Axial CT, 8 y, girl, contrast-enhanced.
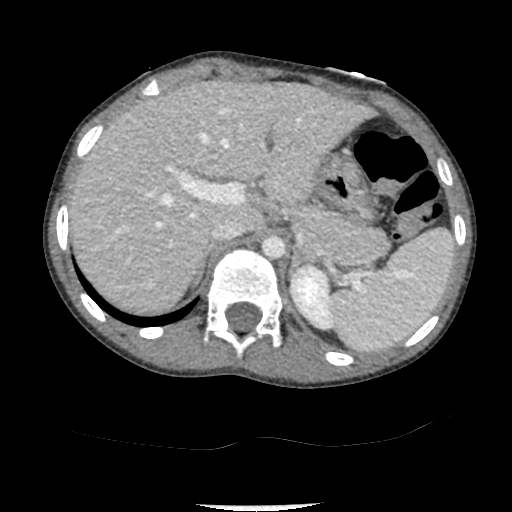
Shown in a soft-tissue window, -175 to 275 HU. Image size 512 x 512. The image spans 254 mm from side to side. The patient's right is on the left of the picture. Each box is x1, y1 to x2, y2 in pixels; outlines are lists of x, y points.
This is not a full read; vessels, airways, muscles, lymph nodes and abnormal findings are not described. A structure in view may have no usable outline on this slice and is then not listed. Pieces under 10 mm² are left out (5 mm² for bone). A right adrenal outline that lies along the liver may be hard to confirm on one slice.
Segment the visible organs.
[{"structure": "liver", "location": ["outline [201, 81, 298, 82, 379, 113, 360, 121, 327, 151, 319, 161, 305, 194, 287, 213, 243, 235, 209, 243, 184, 293, 171, 307, 154, 312, 130, 311, 105, 298, 76, 261, 70, 230, 73, 189, 92, 148, 120, 114, 143, 100]"]},
{"structure": "right lung", "location": ["outline [82, 278, 104, 302, 106, 302, 112, 308, 130, 316, 136, 316, 138, 318, 155, 318, 157, 316, 165, 316, 167, 314, 177, 312, 188, 305, 190, 305, 191, 307, 183, 316, 170, 323, 164, 323, 162, 325, 133, 325, 131, 323, 127, 323, 115, 317, 105, 309, 103, 309, 86, 290, 82, 282]"]},
{"structure": "right adrenal gland", "location": ["outline [206, 250, 208, 251, 208, 254, 202, 276, 197, 286, 191, 289, 190, 286, 198, 271]"]},
{"structure": "spinal canal", "location": ["x1=226 y1=301 x2=261 y2=332"]},
{"structure": "left adrenal gland", "location": ["outline [291, 245, 293, 245, 301, 254, 310, 257, 316, 261, 305, 261, 297, 265, 292, 271, 289, 281, 287, 281, 287, 272, 292, 260]"]},
{"structure": "left kidney", "location": ["x1=291 y1=266 x2=333 y2=329"]},
{"structure": "pancreas", "location": ["outline [304, 203, 317, 204, 351, 222, 383, 230, 390, 241, 389, 251, 379, 259, 364, 265, 345, 266, 336, 263, 295, 224, 293, 213, 299, 205]"]},
{"structure": "stomach", "location": ["outline [334, 151, 346, 155, 359, 168, 375, 208, 376, 219, 374, 222, 366, 222, 353, 217, 327, 204, 318, 195, 315, 188, 320, 168, 328, 155]"]},
{"structure": "spleen", "location": ["outline [434, 228, 448, 230, 454, 240, 449, 275, 435, 308, 412, 333, 394, 345, 371, 352, 349, 348, 334, 329, 334, 293, 340, 288, 360, 285, 402, 245]"]},
{"structure": "large intestine", "location": ["outline [367, 126, 412, 135, 427, 153, 429, 164, 442, 185, 439, 198, 445, 209, 442, 218, 399, 244, 390, 237, 388, 212, 392, 199, 374, 193, 363, 170, 349, 152, 355, 136]"]},
{"structure": "skeleton", "location": ["x1=56 y1=206 x2=68 y2=249", "x1=78 y1=126 x2=102 y2=156", "x1=81 y1=294 x2=104 y2=321", "x1=140 y1=327 x2=162 y2=338", "x1=143 y1=80 x2=158 y2=95", "outline [235, 250, 251, 251, 268, 261, 273, 269, 277, 292, 281, 299, 281, 308, 277, 316, 277, 346, 274, 345, 271, 334, 260, 336, 256, 331, 263, 313, 258, 305, 246, 300, 229, 303, 224, 310, 228, 324, 226, 330, 240, 344, 250, 336, 254, 338, 239, 354, 231, 342, 216, 335, 212, 330, 207, 331, 208, 294, 215, 268, 227, 254]", "x1=326 y1=351 x2=352 y2=366", "x1=406 y1=316 x2=437 y2=345", "x1=438 y1=160 x2=451 y2=185", "x1=454 y1=215 x2=465 y2=244"]},
{"structure": "outer skin contour", "location": ["outline [207, 51, 240, 52, 370, 76, 414, 104, 440, 135, 457, 162, 471, 195, 476, 228, 475, 253, 467, 287, 455, 316, 438, 341, 420, 357, 389, 373, 330, 387, 285, 387, 233, 375, 173, 376, 145, 369, 120, 356, 95, 338, 69, 310, 50, 275, 43, 243, 46, 204, 68, 141, 93, 109, 135, 78, 168, 62]"]}]